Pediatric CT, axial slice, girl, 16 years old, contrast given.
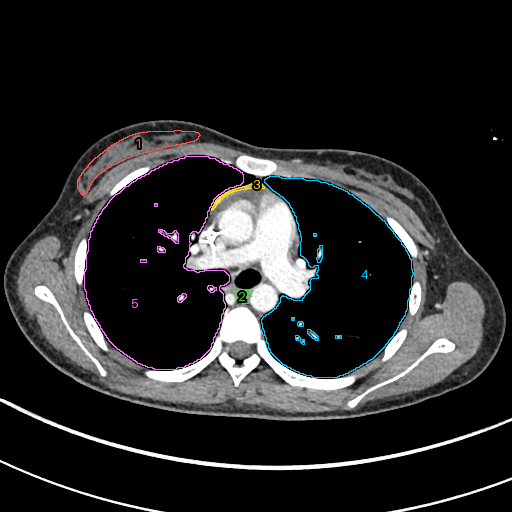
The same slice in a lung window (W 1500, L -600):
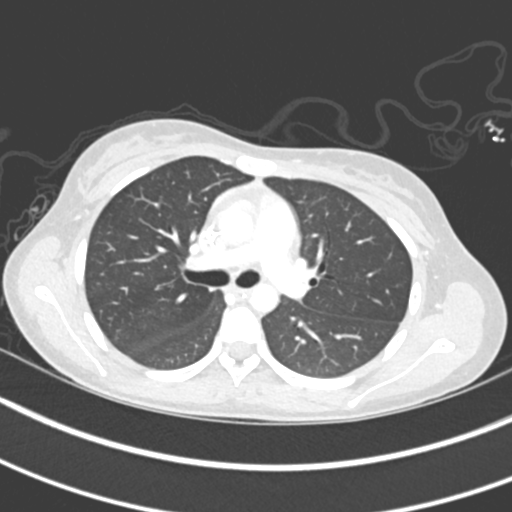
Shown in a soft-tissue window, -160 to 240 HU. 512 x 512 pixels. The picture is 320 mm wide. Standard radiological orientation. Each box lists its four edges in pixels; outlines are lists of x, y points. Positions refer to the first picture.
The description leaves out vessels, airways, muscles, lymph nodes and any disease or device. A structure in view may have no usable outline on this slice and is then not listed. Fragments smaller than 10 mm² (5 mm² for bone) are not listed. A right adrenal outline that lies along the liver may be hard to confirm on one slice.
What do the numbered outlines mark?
1: right breast
2: esophagus
3: thymus
4: left lung
5: right lung
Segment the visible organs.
| Structure | Location |
|---|---|
| Right breast | outline (174, 130) (195, 131) (200, 135) (194, 141) (162, 147) (126, 158) (100, 173) (93, 180) (84, 195) (80, 193) (77, 187) (79, 176) (88, 164) (108, 147) (135, 133) |
| Right lung | outline (185, 156) (215, 158) (243, 174) (240, 185) (226, 189) (213, 200) (200, 231) (190, 234) (191, 243) (183, 265) (197, 272) (224, 270) (229, 281) (219, 287) (225, 308) (210, 349) (200, 359) (184, 367) (154, 369) (137, 363) (117, 349) (94, 318) (84, 289) (88, 239) (98, 215) (115, 194) (151, 170) with a hole (159, 229) (166, 233) (175, 230) (178, 242) |
| Thymus | outline (256, 181) (259, 181) (264, 186) (264, 188) (254, 187) (230, 192) (225, 195) (211, 210) (215, 200) (225, 192) (248, 185) |
| Spinal canal | left=228, top=341, right=250, bottom=358 |
| Esophagus | left=235, top=289, right=250, bottom=303 |
| Left lung | outline (269, 176) (318, 180) (347, 191) (385, 221) (411, 259) (413, 274) (407, 309) (396, 331) (372, 359) (343, 375) (312, 377) (299, 373) (282, 364) (268, 348) (262, 317) (276, 307) (282, 295) (301, 300) (310, 289) (310, 279) (318, 277) (318, 266) (310, 267) (300, 255) (301, 237) (292, 209) (264, 182) with a hole (320, 245) (322, 246) (322, 257) (318, 262) (316, 258) |
| Left breast | outline (324, 159) (345, 160) (389, 172) (412, 186) (421, 195) (425, 206) (423, 209) (420, 209) (388, 189) (368, 179) (339, 167) (323, 163) (322, 160) |
| Bones | outline (40, 285) (45, 286) (51, 292) (63, 314) (67, 325) (78, 337) (84, 348) (102, 367) (105, 372) (104, 375) (100, 373) (92, 359) (73, 338) (55, 306) (39, 298) (35, 294) (34, 290) (37, 286); left=74, top=240, right=86, bottom=283; outline (85, 313) (89, 314) (97, 325) (101, 332) (106, 349) (100, 347) (92, 337) (84, 320); outline (140, 168) (148, 169) (144, 173) (132, 179) (114, 193) (111, 193) (113, 188) (122, 179); outline (238, 308) (248, 310) (256, 319) (260, 339) (264, 342) (269, 354) (284, 367) (309, 378) (338, 379) (352, 376) (353, 381) (344, 387) (331, 390) (293, 386) (264, 359) (258, 351) (256, 342) (248, 343) (243, 340) (232, 342) (221, 340) (221, 347) (216, 356) (197, 373) (183, 381) (167, 382) (147, 375) (149, 371) (179, 370) (204, 358) (220, 336) (225, 314); outline (224, 352) (234, 361) (232, 364) (233, 367) (243, 367) (244, 360) (254, 354) (259, 358) (259, 361) (240, 380) (239, 383) (235, 385) (233, 378) (219, 359) (219, 357); left=237, top=156, right=276, bottom=175; outline (440, 338) (445, 338) (450, 341) (454, 345) (454, 348) (449, 352) (433, 352) (428, 354) (402, 376) (367, 392) (353, 407) (348, 405) (348, 403) (351, 400) (363, 394) (374, 386) (381, 384) (404, 372) (417, 361) (436, 340); outline (402, 330) (406, 331) (406, 335) (401, 345) (389, 358) (386, 360) (383, 359) (386, 347) (391, 340); outline (388, 218) (397, 222) (410, 237) (417, 252) (414, 256) (411, 254) (402, 240) (389, 224); left=409, top=283, right=421, bottom=314 |
| Skin surface | outline (152, 120) (192, 122) (266, 148) (336, 148) (364, 152) (404, 168) (431, 193) (456, 238) (487, 273) (501, 297) (505, 327) (493, 358) (468, 383) (412, 407) (373, 417) (325, 423) (165, 413) (111, 399) (63, 373) (22, 332) (1, 290) (1, 273) (14, 251) (48, 213) (80, 157) (111, 132) |